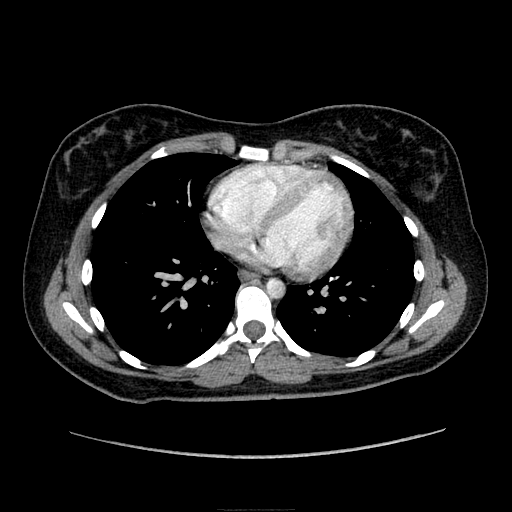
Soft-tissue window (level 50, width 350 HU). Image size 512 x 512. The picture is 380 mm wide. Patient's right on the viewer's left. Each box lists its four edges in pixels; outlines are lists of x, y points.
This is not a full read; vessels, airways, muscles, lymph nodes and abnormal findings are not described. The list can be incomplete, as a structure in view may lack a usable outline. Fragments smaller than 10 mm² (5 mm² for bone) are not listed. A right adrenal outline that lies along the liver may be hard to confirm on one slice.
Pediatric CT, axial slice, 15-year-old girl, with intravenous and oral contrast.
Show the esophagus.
At left=255, top=276, right=268, bottom=287.
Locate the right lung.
Outline (190, 153) (218, 154) (235, 162) (205, 184) (197, 200) (197, 217) (213, 251) (235, 268) (239, 285) (225, 328) (202, 353) (175, 365) (149, 363) (117, 342) (94, 301) (94, 234) (116, 193) (142, 167) (159, 158) with a hole (191, 177) (192, 206) (189, 208) (185, 186) with a hole (145, 201) (155, 201) (156, 206) (147, 206) with a hole (173, 257) (180, 261) (177, 266) (171, 260) with a hole (155, 271) (179, 271) (187, 277) (196, 275) (198, 282) (186, 292) (179, 289) (179, 282) (163, 288) (153, 276) with a hole (204, 273) (214, 281) (211, 286) (200, 280) with a hole (177, 293) (187, 299) (188, 307) (181, 310) (175, 303) (161, 312) (161, 307).
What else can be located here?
- Spinal canal: left=244, top=320, right=265, bottom=339
- Left lung: outline (333, 164) (344, 166) (375, 185) (403, 220) (413, 249) (413, 289) (409, 301) (389, 332) (379, 342) (355, 355) (334, 355) (304, 348) (290, 336) (276, 314) (289, 287) (306, 286) (305, 292) (311, 296) (314, 293) (311, 284) (325, 278) (326, 283) (319, 294) (326, 298) (330, 294) (330, 283) (340, 277) (331, 272) (352, 243) (356, 212) (346, 184) (330, 168) with a hole (339, 295) (344, 295) (346, 301) (341, 302) (337, 298) with a hole (318, 305) (326, 307) (325, 314) (309, 312)
- Heart: outline (247, 161) (317, 166) (337, 176) (346, 187) (353, 207) (352, 235) (340, 257) (321, 277) (308, 282) (292, 282) (241, 269) (227, 261) (208, 240) (198, 214) (200, 196) (214, 178)
- Right breast: outline (137, 104) (178, 108) (209, 118) (219, 125) (205, 132) (164, 138) (141, 152) (97, 192) (68, 238) (38, 234) (34, 224) (42, 187) (61, 141) (101, 114)
- Left breast: outline (350, 105) (379, 106) (409, 114) (447, 138) (459, 161) (473, 224) (472, 237) (439, 240) (396, 188) (379, 173) (332, 147) (301, 141) (292, 131) (294, 124) (309, 112)
- Bones: outline (65, 302) (71, 304) (77, 310) (82, 319) (91, 328) (92, 330) (90, 332) (87, 331) (69, 316) (63, 306); left=81, top=260, right=91, bottom=284; left=90, top=308, right=103, bottom=329; left=91, top=204, right=105, bottom=227; outline (123, 351) (136, 358) (139, 361) (139, 364) (143, 367) (136, 367) (126, 362) (120, 355) (120, 353); left=152, top=148, right=165, bottom=157; outline (245, 287) (257, 288) (268, 298) (273, 324) (275, 325) (279, 322) (288, 336) (309, 355) (300, 355) (288, 349) (285, 342) (273, 328) (271, 329) (272, 333) (277, 339) (268, 342) (259, 342) (258, 340) (265, 333) (266, 327) (263, 322) (257, 319) (250, 319) (242, 327) (244, 335) (249, 339) (248, 342) (243, 342) (238, 339) (232, 341) (227, 345) (227, 349) (223, 353) (218, 352) (214, 357) (201, 365) (190, 367) (188, 364) (212, 346) (218, 346) (237, 332) (237, 298); left=227, top=323, right=234, bottom=333; left=240, top=146, right=267, bottom=160; left=248, top=348, right=260, bottom=362; outline (333, 156) (343, 158) (355, 164) (365, 171) (367, 173) (367, 176) (336, 161) (333, 158); outline (368, 351) (372, 351) (374, 353) (369, 360) (359, 365) (347, 365) (355, 361) (361, 354); outline (410, 304) (413, 305) (413, 312) (407, 323) (402, 327) (400, 325) (400, 318) (405, 309); left=404, top=217, right=417, bottom=235; outline (440, 300) (443, 301) (441, 309) (434, 316) (422, 322) (411, 332) (409, 329) (422, 317) (427, 309) (433, 303) (438, 302); left=414, top=261, right=424, bottom=280
- Skin surface: outline (133, 104) (160, 104) (208, 118) (253, 123) (275, 122) (325, 106) (367, 104) (401, 110) (432, 125) (455, 151) (471, 217) (485, 253) (487, 296) (483, 314) (472, 335) (455, 354) (430, 371) (359, 391) (318, 397) (134, 403) (111, 397) (69, 373) (42, 348) (26, 318) (22, 281) (30, 230) (48, 166) (63, 139) (86, 121)